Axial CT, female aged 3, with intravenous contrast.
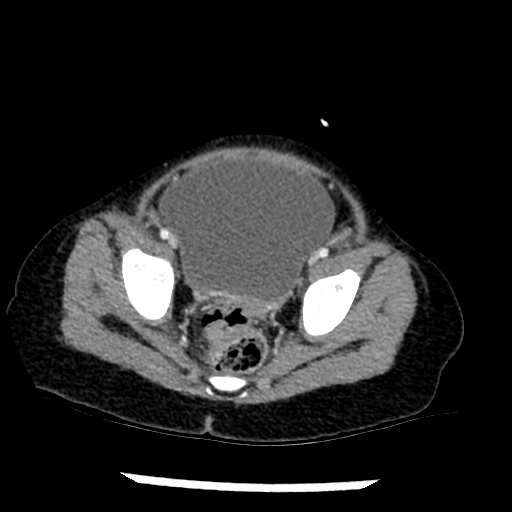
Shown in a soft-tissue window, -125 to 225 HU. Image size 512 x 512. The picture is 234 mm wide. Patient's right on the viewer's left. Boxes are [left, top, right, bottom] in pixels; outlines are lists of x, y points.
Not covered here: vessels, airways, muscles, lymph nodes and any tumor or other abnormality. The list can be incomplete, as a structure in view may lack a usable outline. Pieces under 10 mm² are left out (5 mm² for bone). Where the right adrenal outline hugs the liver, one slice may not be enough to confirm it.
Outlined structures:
Bladder: outline 237,154 275,158 306,171 321,183 333,204 334,220 327,237 303,261 293,290 278,304 231,295 200,294 191,290 185,282 178,239 159,209 162,194 178,177 208,160; area 40.6 cm². Rectum: outline 215,302 234,302 241,305 252,325 264,333 268,354 263,364 255,371 226,375 214,373 204,365 196,336 195,317 203,307; area 8.9 cm². The bone is at outline 132,249 138,249 147,255 166,261 172,270 173,286 169,305 165,313 157,319 150,319 142,315 128,297 122,273 122,261 124,254; [210, 376, 244, 389]; outline 347,270 352,271 358,278 356,292 349,309 342,320 328,332 319,335 309,334 303,325 303,300 308,286 328,276 341,274. Body surface (skin): outline 237,133 288,136 321,151 354,180 387,223 427,257 449,283 461,311 462,336 433,397 418,413 360,433 309,443 244,445 142,429 58,397 42,388 31,375 12,331 9,303 19,270 36,243 67,216 172,156 212,138.